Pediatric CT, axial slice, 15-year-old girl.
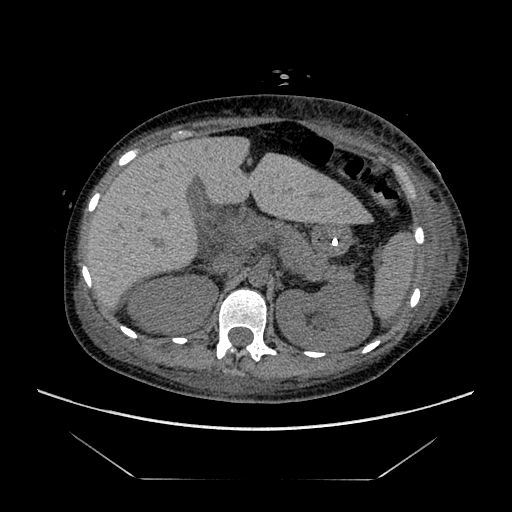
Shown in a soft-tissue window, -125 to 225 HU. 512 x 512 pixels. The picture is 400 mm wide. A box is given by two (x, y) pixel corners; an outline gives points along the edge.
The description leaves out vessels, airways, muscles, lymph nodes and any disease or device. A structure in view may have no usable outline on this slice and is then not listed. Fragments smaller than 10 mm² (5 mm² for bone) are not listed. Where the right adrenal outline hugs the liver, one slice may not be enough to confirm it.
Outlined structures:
| Label | Position |
|---|---|
| Spinal canal | (228, 327)-(252, 346) |
| Liver | outline (216, 137) (247, 139) (248, 153) (238, 168) (248, 176) (268, 151) (274, 152) (337, 183) (374, 220) (311, 223) (284, 219) (263, 211) (250, 191) (241, 201) (218, 203) (210, 199) (202, 180) (195, 173) (185, 191) (196, 237) (194, 256) (186, 265) (155, 271) (134, 280) (119, 296) (116, 305) (108, 309) (95, 295) (88, 257) (90, 228) (104, 194) (126, 168) (152, 150) (168, 144) |
| Gallbladder | (187, 179)-(209, 215) |
| Spleen | outline (398, 232) (409, 232) (413, 235) (415, 242) (413, 268) (406, 292) (398, 308) (390, 317) (381, 319) (374, 310) (374, 283) (382, 251) (387, 242) |
| Stomach | (310, 224)-(352, 256) |
| Pancreas | outline (256, 217) (270, 218) (293, 227) (306, 239) (314, 251) (319, 256) (326, 258) (331, 265) (354, 268) (353, 277) (351, 279) (311, 280) (294, 273) (282, 262) (280, 245) (276, 240) (269, 239) (261, 243) (254, 243) (246, 238) (242, 227) (248, 220) |
| Large intestine | outline (308, 132) (329, 138) (341, 148) (371, 162) (390, 176) (399, 186) (402, 194) (402, 205) (397, 216) (390, 216) (368, 191) (337, 171) (325, 165) (308, 163) (276, 146) (276, 140) (280, 137) (301, 138) |
| Right kidney | outline (182, 274) (205, 276) (217, 286) (218, 296) (206, 320) (196, 329) (180, 334) (157, 334) (139, 328) (126, 311) (126, 300) (131, 290) (152, 278) |
| Left kidney | outline (332, 280) (358, 285) (372, 318) (372, 328) (368, 335) (357, 345) (336, 351) (308, 349) (289, 341) (276, 320) (275, 304) (278, 295) (289, 289) (312, 294) |
| Bones | (82, 267)-(91, 284); (89, 194)-(99, 210); (120, 152)-(134, 164); (122, 327)-(135, 337); (174, 338)-(185, 343); outline (238, 290) (255, 292) (263, 300) (265, 305) (265, 323) (262, 338) (264, 344) (273, 353) (264, 353) (258, 359) (255, 359) (247, 349) (253, 341) (253, 332) (244, 325) (237, 325) (232, 327) (227, 333) (230, 346) (221, 357) (217, 355) (217, 347) (220, 340) (220, 310) (224, 301); (306, 352)-(322, 357); (363, 342)-(378, 352); (410, 290)-(419, 305); (416, 229)-(423, 242) |
| Skin surface | outline (281, 92) (336, 100) (372, 112) (407, 135) (434, 164) (457, 205) (467, 237) (467, 273) (454, 307) (437, 328) (380, 376) (353, 389) (308, 401) (230, 403) (200, 399) (147, 385) (105, 367) (90, 356) (76, 339) (64, 304) (66, 231) (72, 205) (89, 176) (121, 138) (167, 110) (213, 98) |